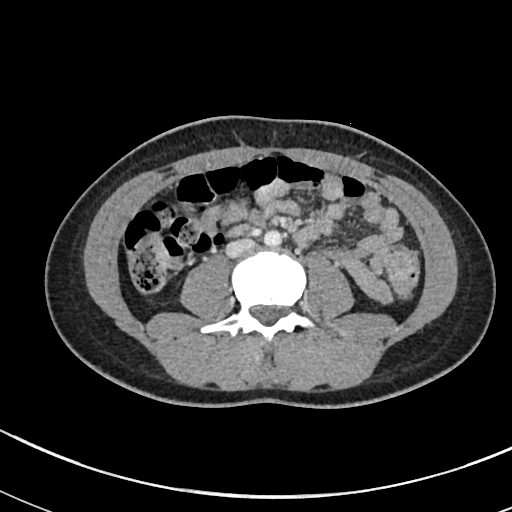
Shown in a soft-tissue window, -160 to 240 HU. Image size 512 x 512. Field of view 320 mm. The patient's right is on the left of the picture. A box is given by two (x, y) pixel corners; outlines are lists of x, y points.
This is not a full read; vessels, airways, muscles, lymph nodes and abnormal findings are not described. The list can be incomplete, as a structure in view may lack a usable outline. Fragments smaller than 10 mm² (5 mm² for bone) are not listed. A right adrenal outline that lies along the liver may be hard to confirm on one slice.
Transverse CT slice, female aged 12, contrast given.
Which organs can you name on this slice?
Large bowel and small bowel.
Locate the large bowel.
Outline (157, 195) (167, 196) (176, 207) (169, 232) (187, 251) (187, 261) (171, 273) (163, 289) (147, 295) (140, 293) (130, 279) (122, 236) (131, 216); (385, 246)-(420, 300); area 23.5 cm².
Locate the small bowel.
Outline (269, 154) (283, 154) (354, 176) (369, 191) (379, 193) (383, 206) (397, 209) (397, 226) (404, 229) (403, 243) (386, 252) (381, 275) (393, 297) (390, 304) (381, 304) (370, 298) (342, 265) (322, 251) (352, 249) (364, 236) (380, 231) (377, 223) (364, 218) (364, 209) (360, 205) (349, 205) (336, 229) (306, 249) (300, 249) (292, 241) (293, 233) (323, 214) (329, 204) (339, 201) (338, 198) (324, 199) (320, 187) (292, 188) (278, 197) (297, 202) (301, 208) (300, 216) (276, 214) (268, 220) (266, 228) (254, 227) (203, 253) (192, 252) (171, 232) (170, 226) (178, 211) (174, 186) (180, 176) (240, 164); area 61.3 cm².
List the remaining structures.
- Bone: outline (264, 251) (285, 254) (297, 262) (303, 269) (305, 285) (301, 295) (291, 305) (256, 304) (247, 309) (249, 314) (266, 327) (272, 326) (291, 313) (306, 318) (311, 325) (296, 324) (290, 332) (279, 329) (270, 339) (257, 330) (244, 332) (240, 326) (234, 335) (227, 330) (202, 332) (203, 327) (240, 312) (242, 306) (232, 285) (232, 274) (239, 263)
- Body surface (skin): outline (232, 115) (321, 120) (356, 128) (412, 158) (450, 192) (481, 232) (495, 275) (495, 299) (489, 324) (467, 357) (429, 383) (366, 405) (334, 409) (278, 403) (193, 407) (158, 401) (126, 389) (92, 369) (66, 345) (50, 317) (44, 273) (50, 245) (69, 210) (112, 165) (147, 140) (189, 122)